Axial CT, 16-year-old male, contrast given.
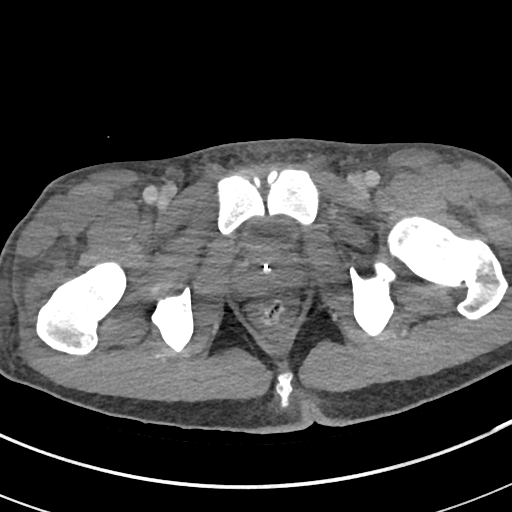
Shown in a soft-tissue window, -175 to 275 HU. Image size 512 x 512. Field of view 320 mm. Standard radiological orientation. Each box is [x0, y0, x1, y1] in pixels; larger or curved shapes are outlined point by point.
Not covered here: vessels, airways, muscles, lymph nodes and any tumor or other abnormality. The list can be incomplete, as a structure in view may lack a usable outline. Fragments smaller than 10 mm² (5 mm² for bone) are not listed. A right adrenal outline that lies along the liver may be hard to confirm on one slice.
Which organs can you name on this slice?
Urinary bladder, rectum, right proximal femur and left proximal femur.
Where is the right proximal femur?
Outline 105,263 119,266 125,276 125,285 119,299 94,327 97,337 95,346 83,354 69,353 51,346 37,330 41,309 60,286; 19.6 cm².
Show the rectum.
At [244, 296, 299, 341]; 7.1 cm².
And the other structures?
- Urinary bladder: [241, 216, 296, 253]; 6.6 cm²
- Left proximal femur: outline 409,217 423,218 457,238 479,241 489,249 506,283 500,300 490,310 475,318 465,316 458,310 458,305 468,294 468,288 462,282 451,285 423,277 392,251 389,245 391,231; 24.3 cm²
- Other bones: [152, 288, 193, 352]; [218, 175, 264, 234]; [267, 169, 317, 224]; [277, 374, 291, 405]; [350, 262, 394, 336]
- Skin surface: outline 277,138 362,144 446,144 481,154 509,172 510,367 455,393 391,417 348,427 314,425 291,433 262,435 183,429 112,417 1,377 1,244 51,182 64,174 96,164 168,158 221,144